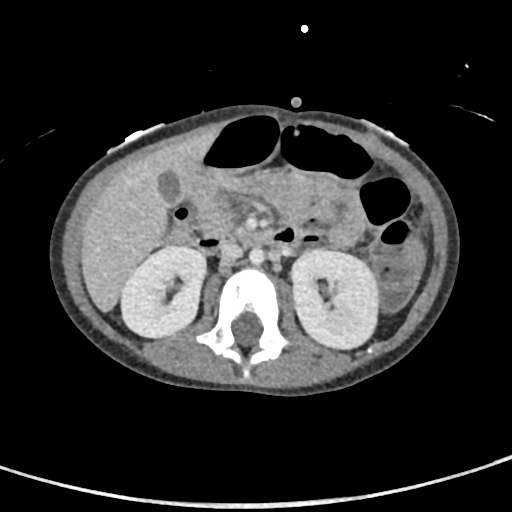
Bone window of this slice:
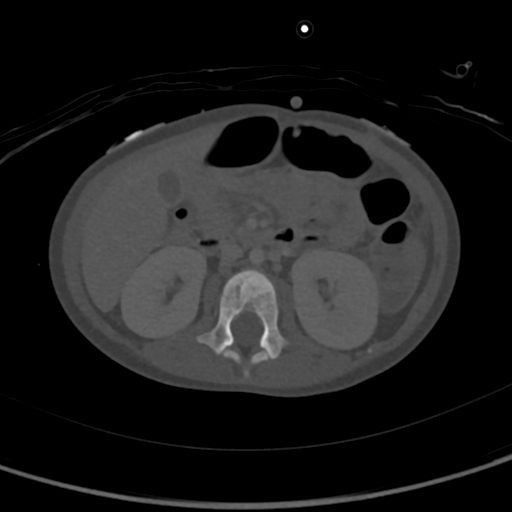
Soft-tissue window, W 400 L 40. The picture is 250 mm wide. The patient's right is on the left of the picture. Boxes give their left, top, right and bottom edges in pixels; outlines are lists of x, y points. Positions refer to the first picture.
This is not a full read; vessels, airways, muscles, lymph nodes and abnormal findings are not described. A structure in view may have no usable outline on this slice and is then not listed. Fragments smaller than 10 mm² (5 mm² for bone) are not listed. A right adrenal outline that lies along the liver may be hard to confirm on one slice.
CT, axial slice, boy aged 3, contrast given.
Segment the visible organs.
Spinal canal: left=231, top=311, right=262, bottom=345. Liver at outline (215, 127) (218, 129) (216, 133) (186, 177) (173, 166) (163, 168) (155, 176) (157, 196) (167, 212) (162, 235) (130, 274) (115, 303) (108, 310) (101, 310) (87, 287) (82, 253) (84, 227) (99, 196) (127, 165). The gallbladder is at left=156, top=167, right=183, bottom=207. The duodenum is at outline (265, 231) (268, 231) (273, 235) (273, 241) (270, 244) (242, 246) (237, 243) (227, 241) (224, 242) (218, 248) (214, 255) (210, 256) (204, 254) (196, 246) (195, 243) (195, 239) (198, 236) (205, 234) (255, 235). The small intestine is at outline (197, 164) (202, 169) (233, 174) (293, 170) (351, 184) (356, 189) (367, 229) (352, 247) (314, 246) (292, 256) (284, 247) (271, 247) (275, 240) (273, 227) (279, 214) (259, 196) (234, 193) (241, 212) (237, 228) (222, 233) (198, 232) (193, 222) (192, 207) (182, 202) (184, 180). The large intestine is at left=163, top=205, right=195, bottom=246; outline (255, 114) (270, 114) (286, 124) (300, 121) (347, 134) (362, 144) (374, 159) (368, 178) (394, 175) (407, 183) (412, 198) (404, 215) (425, 244) (427, 262) (417, 288) (397, 313) (384, 313) (380, 308) (378, 281) (368, 256) (368, 246) (374, 235) (368, 227) (355, 184) (324, 174) (302, 172) (287, 164) (279, 152) (265, 165) (248, 171) (225, 171) (200, 165) (206, 149) (227, 121). Right kidney at outline (172, 246) (195, 249) (205, 258) (197, 309) (192, 320) (174, 333) (155, 338) (145, 337) (125, 323) (121, 310) (122, 292) (144, 260). The left kidney is at outline (314, 248) (354, 256) (365, 262) (373, 273) (378, 291) (375, 327) (368, 339) (356, 347) (338, 349) (323, 345) (308, 334) (300, 320) (293, 295) (291, 269) (300, 256). The skeleton is at outline (243, 270) (256, 270) (273, 285) (277, 303) (277, 329) (285, 341) (276, 357) (256, 363) (252, 362) (252, 357) (261, 349) (260, 339) (264, 327) (259, 316) (249, 306) (239, 312) (230, 324) (233, 337) (230, 348) (237, 353) (239, 357) (237, 360) (217, 353) (198, 340) (201, 335) (210, 332) (216, 326) (224, 287) (231, 277). The outer skin contour is at outline (245, 105) (274, 106) (291, 112) (329, 112) (357, 118) (382, 136) (414, 152) (433, 171) (451, 201) (459, 232) (459, 261) (443, 310) (425, 336) (404, 357) (379, 373) (347, 387) (313, 395) (266, 395) (241, 390) (194, 389) (157, 381) (129, 369) (99, 349) (68, 316) (54, 287) (50, 272) (52, 228) (66, 195) (87, 169) (103, 154) (123, 150) (167, 124) (208, 110).